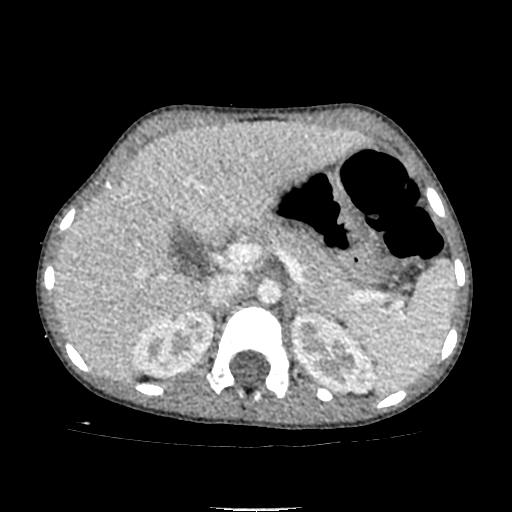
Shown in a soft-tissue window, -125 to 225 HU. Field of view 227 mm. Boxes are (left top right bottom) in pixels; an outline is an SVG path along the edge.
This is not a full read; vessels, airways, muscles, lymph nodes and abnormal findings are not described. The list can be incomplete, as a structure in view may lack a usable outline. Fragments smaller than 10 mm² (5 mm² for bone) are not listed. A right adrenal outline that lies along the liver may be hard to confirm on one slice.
Axial CT, boy aged 4, with intravenous contrast.
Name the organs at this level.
Liver, right kidney, gallbladder, right adrenal, vertebral canal, pancreas, stomach, left kidney, left adrenal, large bowel, spleen and small bowel.
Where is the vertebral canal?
At (228 351 268 384).
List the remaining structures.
- Liver: outline M256 121H286L348 130L363 134L373 142L353 146L337 159L308 169L287 181L252 222L236 226L221 244L209 243L186 223L172 222L163 242L167 263L181 277L205 285L203 301L170 318L153 321L137 334L131 352L137 377L117 379L100 373L72 346L56 308V269L68 233L85 208L113 187L132 159L154 140L193 128Z
- Right kidney: outline M192 311L205 312L213 321L212 336L204 354L188 368L166 377L153 376L139 370L133 360V351L140 333L154 323L173 320L181 314Z
- Gallbladder: (166 223 212 281)
- Right adrenal: (204 306 218 319)
- Pancreas: outline M268 223L290 228L312 239L348 276L362 285L350 293L349 299L370 302L376 308L359 309L340 318L312 301L306 294L302 271L295 259L284 250L259 240L257 230Z
- Stomach: outline M315 169L325 170L331 176L343 202L375 251L387 275L385 281H366L351 276L308 231L270 214L269 207L280 191L299 176Z
- Left kidney: outline M302 313L316 314L335 322L354 338L373 368L374 379L370 389L360 393L334 389L318 381L305 370L296 356L292 343V324Z
- Left adrenal: (296 302 318 311)
- Large bowel: outline M360 146L380 148L393 154L415 177L423 201L445 239L443 249L437 254L425 261L397 259L384 249L361 221L345 197L334 171L341 158Z
- Spleen: outline M440 258L451 263L455 284L453 312L445 338L432 361L414 380L395 390L377 394L374 390L378 375L376 362L348 328L346 318L361 310L404 317L418 278Z
- Small bowel: (382 255 397 270)
- Bone: (44 266 54 289); (60 210 73 229); outline M67 344H70L81 357L88 368L86 371L72 357L66 347Z; (136 384 162 395); outline M248 307H259L268 311L280 326L281 346L288 361L287 387L282 397H278L267 387L266 378L271 364L263 353L255 349H242L232 355L228 367L233 383L224 387L219 393L211 386L207 377L208 374L211 377L213 375L212 369L219 343L229 319L237 311Z; (317 388 332 401); (377 390 405 407); (427 188 444 216); (441 329 455 358); (454 260 461 285)
- Body surface (skin): outline M338 103L366 106L399 126L437 178L459 224L471 266V311L460 353L440 384L414 405L381 421L352 428L304 430L198 423L163 417L110 401L78 381L56 354L42 325L36 293L38 261L52 220L119 137L142 116L172 105L281 108Z